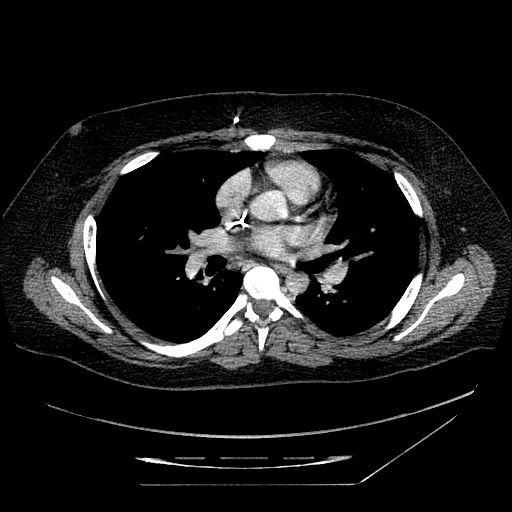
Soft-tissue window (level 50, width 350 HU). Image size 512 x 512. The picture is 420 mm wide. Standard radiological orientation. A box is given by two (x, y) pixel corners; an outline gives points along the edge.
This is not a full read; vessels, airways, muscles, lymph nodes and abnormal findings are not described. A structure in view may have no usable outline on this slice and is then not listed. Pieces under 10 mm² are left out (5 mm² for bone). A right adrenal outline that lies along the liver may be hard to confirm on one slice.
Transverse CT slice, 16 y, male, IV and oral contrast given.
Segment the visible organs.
| Structure | Location |
|---|---|
| Vertebral canal | (255, 299)-(270, 316) |
| Right lung | outline (192, 150) (255, 152) (257, 160) (227, 177) (217, 188) (213, 199) (219, 215) (216, 225) (199, 232) (189, 228) (186, 232) (187, 247) (176, 244) (164, 250) (166, 254) (184, 256) (185, 277) (204, 286) (213, 277) (206, 272) (211, 256) (224, 258) (224, 268) (241, 275) (235, 299) (203, 334) (188, 341) (170, 341) (137, 325) (108, 292) (96, 261) (97, 221) (122, 176) (161, 156) |
| Left lung | outline (310, 150) (346, 150) (388, 174) (407, 201) (417, 227) (417, 264) (401, 296) (376, 323) (349, 335) (336, 335) (324, 330) (296, 302) (314, 281) (323, 294) (338, 294) (337, 286) (345, 279) (351, 263) (374, 253) (370, 249) (347, 257) (340, 255) (316, 272) (300, 267) (342, 250) (351, 242) (349, 236) (338, 243) (327, 241) (338, 217) (338, 192) (330, 177) (304, 157) (303, 153) |
| Heart | outline (271, 156) (294, 156) (306, 160) (328, 177) (336, 198) (333, 222) (320, 245) (306, 255) (284, 261) (256, 259) (237, 251) (228, 241) (217, 215) (216, 197) (223, 184) (251, 164) |
| Esophagus | (276, 264)-(288, 275) |
| Bone | outline (53, 278) (57, 278) (67, 285) (73, 291) (83, 307) (87, 309) (99, 322) (106, 326) (109, 329) (109, 331) (105, 331) (100, 327) (79, 305) (68, 301) (58, 291) (52, 282); (83, 217)-(95, 272); outline (152, 152) (155, 153) (155, 155) (142, 165) (130, 171) (122, 171) (122, 169) (135, 158); outline (239, 296) (243, 296) (245, 298) (246, 303) (251, 307) (258, 317) (255, 320) (251, 320) (245, 315) (246, 307) (244, 306) (240, 308) (229, 320) (231, 322) (238, 322) (240, 324) (239, 327) (232, 333) (224, 335) (220, 340) (213, 342) (193, 353) (181, 356) (161, 353) (149, 346) (149, 344) (155, 346) (176, 346) (186, 344) (200, 338) (214, 326); outline (256, 266) (269, 268) (275, 273) (280, 291) (299, 313) (299, 316) (295, 316) (286, 308) (281, 307) (275, 299) (255, 297) (246, 289) (244, 286) (244, 277) (250, 270); (246, 135)-(274, 149); (258, 328)-(267, 347); (270, 308)-(281, 319); outline (418, 276) (421, 278) (421, 282) (412, 304) (404, 316) (391, 327) (389, 324) (392, 320) (394, 308) (403, 296) (410, 283); outline (397, 174) (402, 176) (414, 191) (421, 207) (421, 213) (419, 214) (415, 212) (412, 208) (396, 180); outline (457, 274) (461, 274) (463, 276) (463, 283) (461, 287) (455, 293) (443, 296) (433, 302) (421, 321) (402, 337) (397, 339) (397, 336) (416, 322) (430, 301) |
| Body surface (skin) | outline (244, 90) (284, 94) (343, 92) (381, 98) (420, 112) (455, 141) (495, 194) (510, 221) (509, 296) (497, 338) (490, 348) (440, 365) (353, 383) (286, 383) (238, 389) (169, 391) (110, 379) (65, 359) (33, 353) (17, 343) (1, 290) (1, 221) (15, 195) (57, 139) (77, 122) (100, 112) (178, 96) |